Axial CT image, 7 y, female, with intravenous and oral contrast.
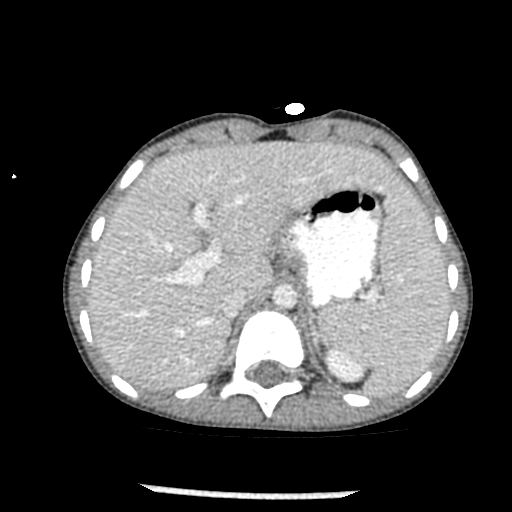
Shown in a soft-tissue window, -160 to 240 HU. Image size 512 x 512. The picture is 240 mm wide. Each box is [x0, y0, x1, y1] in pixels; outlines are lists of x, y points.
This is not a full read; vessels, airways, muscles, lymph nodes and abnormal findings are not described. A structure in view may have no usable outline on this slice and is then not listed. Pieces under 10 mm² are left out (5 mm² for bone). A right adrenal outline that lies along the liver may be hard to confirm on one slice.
Structures:
Spinal canal: [253, 360, 283, 386]
Liver: outline 302,141 348,144 373,152 404,181 431,223 427,224 405,202 367,187 347,185 324,193 292,211 273,232 273,267 269,284 263,293 238,310 221,357 205,377 191,385 150,390 133,385 114,371 104,360 92,333 89,294 104,232 122,198 154,166 179,152 262,142
Spleen: outline 391,201 407,207 435,238 444,268 449,306 443,336 425,369 403,389 373,396 365,390 370,379 369,369 337,348 324,335 319,318 333,306 370,303 382,297 382,237 384,217
Stomach: outline 349,188 370,192 381,206 383,219 377,271 366,289 353,299 332,299 314,309 303,297 293,271 277,258 274,240 288,219 318,199
Left adrenal gland: [309, 317, 328, 349]
Left kidney: [327, 350, 363, 379]
Skeleton: [79, 310, 92, 342]; [81, 259, 91, 286]; [91, 217, 104, 240]; [112, 375, 137, 397]; [120, 160, 143, 188]; [176, 383, 206, 398]; outline 262,311 277,312 292,322 297,330 303,354 300,363 295,367 268,358 261,359 244,371 243,375 247,380 265,389 295,380 300,384 301,388 298,391 283,395 277,401 269,416 250,394 233,393 224,398 221,396 223,389 234,378 236,350 244,326 252,316; [343, 393, 369, 406]; [400, 158, 418, 181]; [405, 371, 431, 397]; [435, 216, 447, 242]; [447, 264, 458, 289]; [447, 311, 458, 340]
Outer skin contour: outline 336,110 373,118 405,142 425,172 465,253 471,275 471,316 463,345 442,382 416,406 392,419 356,429 316,433 189,425 134,408 108,392 91,374 74,343 64,310 63,278 68,255 80,228 120,170 153,137 200,116 238,113 277,125 284,122 293,124 303,118 314,118 323,112